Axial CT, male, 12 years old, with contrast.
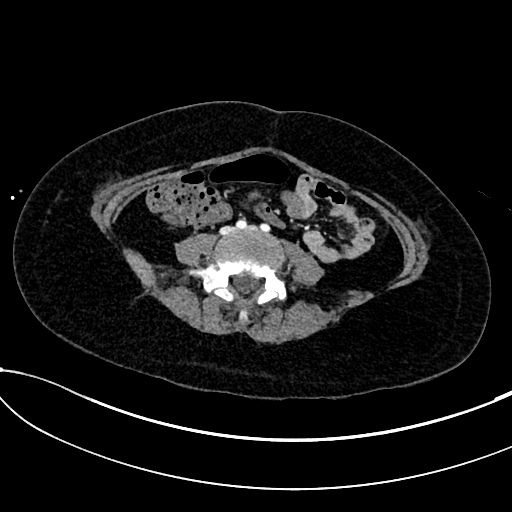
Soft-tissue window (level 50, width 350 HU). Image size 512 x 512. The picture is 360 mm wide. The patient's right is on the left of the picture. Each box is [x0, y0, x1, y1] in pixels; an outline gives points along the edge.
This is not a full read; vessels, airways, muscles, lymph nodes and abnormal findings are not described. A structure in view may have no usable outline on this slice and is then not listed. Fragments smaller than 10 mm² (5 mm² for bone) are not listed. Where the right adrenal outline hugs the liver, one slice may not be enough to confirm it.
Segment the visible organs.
[{"structure": "large intestine", "location": ["outline 197,169 204,173 204,184 213,186 229,205 232,212 230,219 195,229 193,225 186,227 173,225 160,219 149,210 145,197 153,185", "[208, 153, 291, 185]", "outline 261,202 266,202 270,206 274,213 285,223 285,227 282,229 278,228 261,218 256,213 254,206"]},
{"structure": "small intestine", "location": ["outline 251,188 258,188 262,193 263,198 255,199 253,201 253,210 250,212 243,209 239,205 239,202 242,196", "outline 300,174 311,175 342,190 346,193 347,200 355,207 357,216 373,219 375,241 367,252 355,259 340,259 324,263 309,250 301,237 307,230 318,231 324,242 333,246 347,243 354,235 355,228 343,217 330,216 330,201 316,198 311,190 308,194 317,203 317,208 312,215 306,219 289,216 280,191 293,191"]},
{"structure": "bones", "location": ["outline 240,261 244,263 248,262 260,267 266,266 272,270 276,278 283,284 285,295 282,298 276,296 261,303 258,300 265,291 266,280 263,276 255,274 250,269 243,269 228,276 226,289 231,296 230,299 225,299 216,294 213,290 209,291 205,288 204,278 201,274 202,271 210,267 218,270 220,264 225,262"]},
{"structure": "skin surface", "location": ["outline 219,100 249,102 276,110 314,112 357,126 405,156 450,200 475,234 483,250 491,282 489,311 483,332 459,366 408,387 372,391 343,399 247,399 225,393 194,391 116,367 66,343 37,319 18,286 12,246 24,202 40,179 68,153 106,132 172,108"]}]